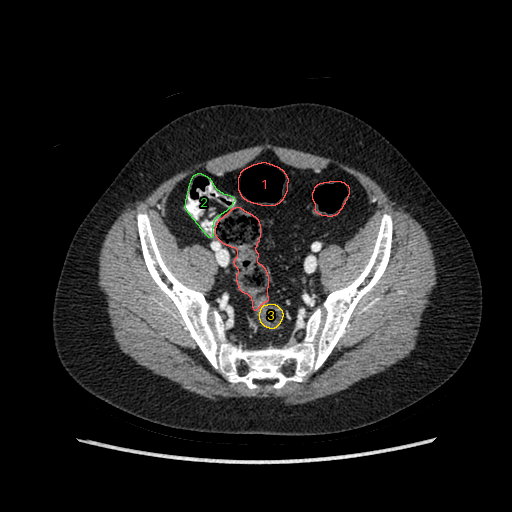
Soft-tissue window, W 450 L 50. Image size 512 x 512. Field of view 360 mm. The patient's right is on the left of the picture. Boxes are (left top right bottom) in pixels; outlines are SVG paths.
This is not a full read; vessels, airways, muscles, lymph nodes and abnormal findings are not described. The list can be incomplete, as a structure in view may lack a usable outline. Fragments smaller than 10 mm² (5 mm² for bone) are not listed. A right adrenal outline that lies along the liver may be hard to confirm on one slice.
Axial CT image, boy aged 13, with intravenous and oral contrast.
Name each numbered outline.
1: large intestine
2: small intestine
3: rectum
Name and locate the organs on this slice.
| Label | Position |
|---|---|
| Small intestine | outline M197 173H201L210 178L218 190L234 198L232 205L214 220L212 226V237H208L204 233L184 206L190 180L192 176Z |
| Large intestine | outline M235 207H240L255 216L260 224V237L255 249L258 253L257 261L265 268L268 275V300L256 310L252 307L251 298L242 292L237 284L236 275L238 270L233 262L237 256V250L222 243L215 235L218 220Z; outline M261 162H266L279 167L284 171L288 178L287 191L283 199L275 205H261L247 201L241 196L238 190V177L240 172L253 164Z; outline M329 181H341L348 185L349 187V194L345 203L339 212L332 216L321 215L317 213L314 209L315 204L312 199V192L314 187L319 183Z |
| Rectum | outline M267 304L277 305L282 310L283 313L280 323L274 328L264 326L259 319V312L261 307Z |
| Skeleton | outline M139 214L147 216L162 261L171 274L184 286L203 295L208 305L206 323L216 344L214 355L216 368L191 336L190 331L185 328V322L173 301L151 276L145 264L141 246L138 230Z; (214 312 223 338); outline M384 215L390 217L392 226L386 268L371 289L359 299L345 331L321 365L316 369L312 367L308 375L301 377V381L287 379L278 388L274 387L280 381L278 377H253L251 382L256 386L254 388L243 381L227 379L220 371L222 344L242 352L286 350L306 338L308 321L319 309L320 322L310 342L314 351L313 364L316 363L328 314L324 303L333 291L347 287L360 276L373 253Z with a hole M237 357L248 366L249 370L244 376L235 372L234 361Z with a hole M290 357L296 359V370L294 376L286 378L278 368Z |
| Outer skin contour | outline M296 103L330 106L371 126L409 162L459 225L477 265L482 298L479 329L461 366L440 387L408 408L372 425L329 435L214 434L174 429L130 415L90 394L62 365L54 343L52 321L56 287L66 253L89 211L134 153L176 118L215 105L275 107Z |